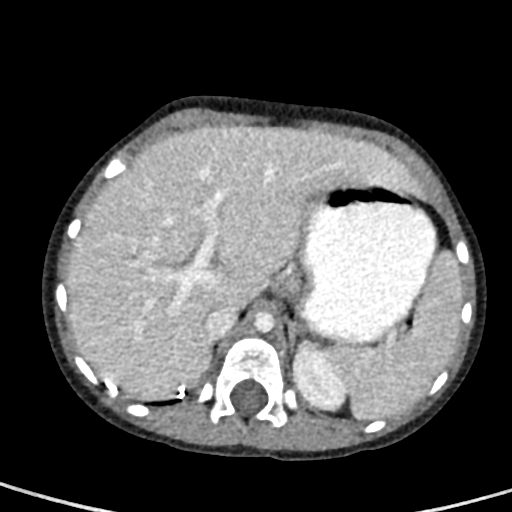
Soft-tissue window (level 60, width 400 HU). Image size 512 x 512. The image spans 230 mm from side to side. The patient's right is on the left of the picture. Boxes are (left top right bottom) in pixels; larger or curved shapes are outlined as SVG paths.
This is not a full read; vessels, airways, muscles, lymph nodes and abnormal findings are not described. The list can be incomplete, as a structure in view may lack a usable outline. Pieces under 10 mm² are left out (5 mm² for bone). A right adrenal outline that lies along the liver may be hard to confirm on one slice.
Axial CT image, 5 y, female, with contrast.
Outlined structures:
[{"structure": "liver", "location": ["outline M212 127L290 128L366 142L403 163L417 178L426 196L419 199L398 185L378 179L350 181L316 191L308 199L299 218L293 257L244 307L235 324L214 345L211 361L202 377L171 397H133L97 374L74 336L70 319V278L78 242L98 199L135 158L167 138Z"], "area": "102.7 cm²"},
{"structure": "spleen", "location": ["outline M442 249L455 256L461 289L459 322L447 360L431 385L397 415L356 418L351 410L350 388L335 371L324 348L333 345L374 346L405 337L413 326L414 310L428 274Z"], "area": "20.9 cm²"},
{"structure": "stomach", "location": ["outline M368 181L390 184L411 195L434 227L437 250L405 321L377 343H341L315 334L296 312L305 279L304 271L296 261L298 231L304 212L317 193Z"], "area": "37.2 cm²"},
{"structure": "pancreas", "location": ["outline M291 262H294L303 273L301 289L297 300L293 305L288 301V299L285 296H278L271 292L272 280L281 270Z"], "area": "1.9 cm²"},
{"structure": "left adrenal gland", "location": ["(283 315 306 353)"]},
{"structure": "left kidney", "location": ["outline M305 340L315 345L323 353L333 371L348 388L345 399L335 410H324L314 407L304 397L294 381V357L299 344Z"], "area": "5.1 cm²"},
{"structure": "bones", "location": ["(56 285 66 310)", "(68 219 80 237)", "(75 357 95 383)", "(105 159 125 177)", "(128 405 148 416)", "(199 383 212 401)", "outline M246 338L261 339L275 350L281 374V392L283 395L288 390L294 393L295 407H291L283 397L281 399V408L285 413L286 421L278 427L268 419L257 417L268 403V393L252 376L237 382L231 389L229 400L234 412L221 415L216 422L212 421L211 412L217 402L216 384L228 351L235 343Z", "(365 421 384 432)", "(430 372 447 393)", "(456 242 468 262)", "(461 303 471 322)"]},
{"structure": "skin surface", "location": ["outline M197 95L259 98L363 112L407 133L443 172L481 250L486 278L485 321L477 353L459 387L430 420L408 436L378 449L319 461L191 453L137 437L112 425L90 409L64 377L48 340L42 311L43 265L58 215L85 173L112 145L162 106Z"]}]